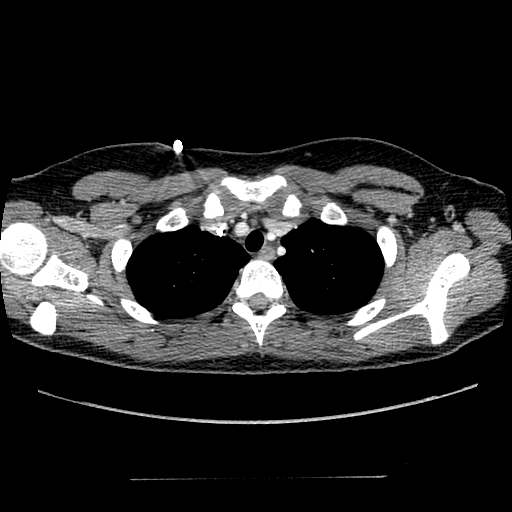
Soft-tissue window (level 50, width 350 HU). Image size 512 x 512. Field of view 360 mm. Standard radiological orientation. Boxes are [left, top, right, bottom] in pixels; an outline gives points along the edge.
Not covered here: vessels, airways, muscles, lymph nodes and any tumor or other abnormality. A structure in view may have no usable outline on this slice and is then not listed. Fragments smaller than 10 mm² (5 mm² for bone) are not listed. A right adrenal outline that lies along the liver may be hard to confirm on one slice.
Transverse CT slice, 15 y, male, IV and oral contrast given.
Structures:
| Organ or tissue | Where |
|---|---|
| Spinal canal | outline 257,293 264,294 270,300 270,307 264,311 255,311 249,306 250,297 |
| Right lung | outline 189,226 219,238 229,238 249,258 237,270 227,294 214,307 192,315 165,317 151,311 136,298 128,279 128,262 146,240 |
| Left lung | outline 309,220 364,232 379,248 383,260 381,277 362,305 339,313 317,313 299,307 292,299 280,272 280,259 286,254 282,239 |
| Esophagus | [259, 246, 274, 260] |
| Bones | outline 16,223 32,225 40,231 45,238 46,251 44,258 41,263 29,273 16,273 4,269 1,265 0,246 2,234 8,227; outline 42,302 50,303 56,311 55,328 49,334 45,334 35,329 30,321 37,307; outline 53,255 55,255 67,266 86,274 87,286 83,290 78,291 53,284 42,286 36,286 32,284 32,278 45,266; [88, 295, 101, 304]; outline 120,239 128,242 132,248 132,251 124,266 120,270 117,270 113,265 111,256 114,245; outline 124,299 135,302 144,308 154,321 154,323 140,321 129,314 122,305 122,300; outline 177,208 181,208 185,211 185,216 187,219 186,224 173,230 162,230 158,228 156,225 157,223 163,217 168,215; outline 212,193 214,193 217,196 219,199 219,203 223,209 222,214 217,215 215,217 211,216 208,212 204,214 206,208 206,201 209,195; outline 276,175 281,176 285,180 285,185 280,185 262,201 258,201 252,198 245,200 240,199 226,185 222,183 223,180 227,177 235,178 246,183 253,183 259,182 266,178 273,177; outline 236,302 244,303 251,310 254,316 264,316 268,310 275,305 282,305 285,308 285,311 280,316 273,319 266,326 260,344 248,321 237,314 232,309 232,306; outline 257,260 267,262 278,274 282,287 282,292 278,297 269,298 260,291 247,297 240,297 236,292 241,283 244,268 250,262; outline 289,195 293,195 300,204 297,215 285,215 282,212 285,202; outline 329,203 333,203 343,212 346,219 344,223 329,223 321,218 324,207; outline 380,299 384,301 383,306 371,319 362,324 351,325 349,323 356,316 361,308; outline 457,253 466,258 469,263 469,269 464,277 455,281 448,289 446,306 442,316 442,323 447,334 444,340 439,343 432,342 429,322 420,313 408,314 395,319 359,339 354,337 357,332 370,324 407,312 421,302 426,296 433,272 445,258; outline 384,227 387,228 395,238 396,253 395,259 391,265 388,265 386,262 382,250 377,242 377,234 |
| Skin surface | outline 338,137 372,138 394,144 444,170 490,184 501,193 510,216 510,295 501,322 492,333 436,361 387,369 259,375 127,369 46,353 24,345 15,337 1,296 0,231 1,215 16,179 88,150 114,144 156,142 234,152 266,152 |